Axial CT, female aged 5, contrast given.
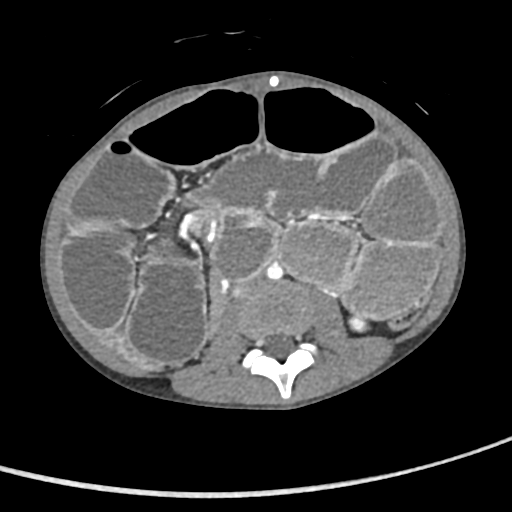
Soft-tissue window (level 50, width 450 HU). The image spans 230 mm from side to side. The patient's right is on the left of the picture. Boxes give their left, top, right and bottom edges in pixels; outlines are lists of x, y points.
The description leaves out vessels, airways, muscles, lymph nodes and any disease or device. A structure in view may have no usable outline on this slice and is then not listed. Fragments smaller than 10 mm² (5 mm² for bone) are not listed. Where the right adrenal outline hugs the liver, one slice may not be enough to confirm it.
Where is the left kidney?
At left=348, top=317, right=369, bottom=332.
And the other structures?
Small intestine: outline (300, 84) (325, 86) (369, 110) (381, 130) (394, 142) (398, 156) (412, 158) (426, 170) (440, 200) (444, 221) (437, 238) (441, 260) (425, 293) (397, 315) (382, 320) (368, 319) (348, 310) (332, 290) (302, 281) (280, 262) (272, 260) (252, 277) (229, 285) (213, 334) (193, 356) (171, 363) (156, 362) (136, 352) (121, 325) (94, 330) (82, 323) (70, 309) (62, 288) (58, 249) (67, 229) (65, 213) (72, 191) (99, 153) (112, 140) (206, 89) (231, 86) (259, 95) (269, 89)
Large intestine: outline (108, 331) (119, 332) (129, 347) (136, 354) (150, 362) (162, 365) (165, 369) (162, 371) (156, 371) (140, 367) (115, 353) (94, 335) (97, 332); outline (428, 292) (430, 293) (430, 296) (425, 307) (412, 323) (406, 327) (397, 330) (391, 329) (389, 327) (388, 323) (391, 320) (415, 305)
Bones: outline (306, 343) (311, 344) (315, 348) (314, 351) (310, 353) (313, 358) (313, 362) (295, 375) (291, 384) (290, 395) (287, 398) (282, 397) (277, 385) (270, 378) (264, 375) (254, 374) (251, 372) (249, 367) (245, 367) (243, 365) (245, 357) (255, 349) (260, 350) (263, 355) (274, 359) (282, 365) (290, 354) (300, 349) (300, 346)
Skin surface: outline (258, 72) (288, 73) (351, 92) (397, 116) (426, 143) (447, 172) (461, 210) (465, 261) (458, 293) (436, 330) (405, 357) (347, 391) (302, 407) (280, 410) (207, 407) (169, 401) (126, 388) (97, 371) (74, 350) (49, 309) (41, 278) (40, 243) (52, 196) (78, 158) (137, 108) (172, 92) (176, 87)